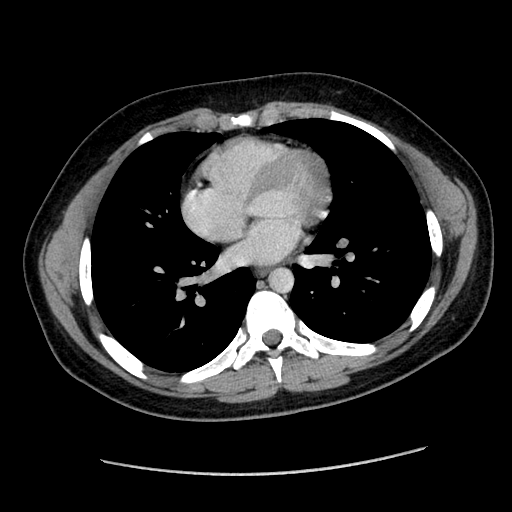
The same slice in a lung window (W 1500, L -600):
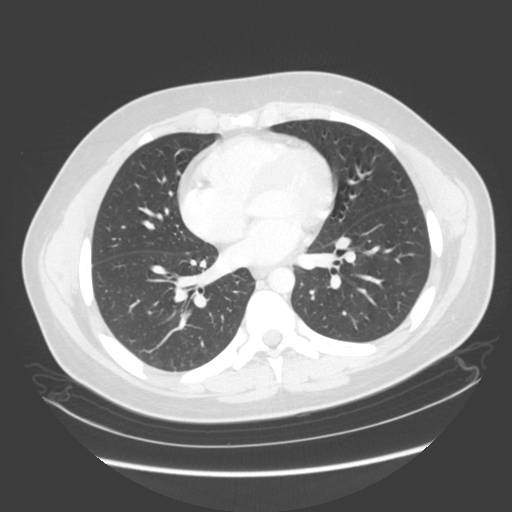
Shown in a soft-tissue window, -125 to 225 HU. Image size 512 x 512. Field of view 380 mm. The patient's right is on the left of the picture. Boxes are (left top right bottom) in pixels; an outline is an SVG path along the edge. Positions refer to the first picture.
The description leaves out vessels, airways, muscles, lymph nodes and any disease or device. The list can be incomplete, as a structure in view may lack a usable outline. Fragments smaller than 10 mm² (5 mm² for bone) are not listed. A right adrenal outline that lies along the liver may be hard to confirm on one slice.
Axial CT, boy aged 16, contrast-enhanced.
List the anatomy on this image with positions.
[{"structure": "right lung", "location": ["outline M175 132H214L219 138L190 161L181 174L177 189L183 223L198 238L212 244L217 249V256L209 266L203 259L199 263L200 273L181 275L173 283L174 300L181 302L188 296L189 289H193V302L202 308L207 300L199 289L239 268H246L255 280V288L232 339L212 359L186 371L159 369L145 363L125 347L102 318L92 286V232L98 209L112 179L139 147Z with a hole M141 207H146L153 215L147 214L140 209Z with a hole M145 221L154 227L147 228L143 224Z with a hole M154 265L162 266L166 272L155 273L151 269Z with a hole M182 313L189 314L186 324L168 335L179 324Z"], "area": "127.7 cm²"},
{"structure": "heart", "location": ["outline M244 133L268 134L304 144L321 157L331 180L330 202L312 232L294 252L274 263H255L228 253L199 237L182 219V201L197 163L220 142Z"], "area": "82.2 cm²"},
{"structure": "esophagus", "location": ["(253 268 265 278)"]},
{"structure": "spinal canal", "location": ["(262 329 280 344)"]},
{"structure": "left lung", "location": ["outline M311 118L350 124L385 146L406 171L425 217L431 250L427 280L406 317L392 331L372 341L327 337L310 328L290 302L296 281L295 266L306 270L337 268L335 261L344 259L352 263L356 258L348 247L350 240L344 236L335 242V248L344 251L340 256L335 250L332 253L307 251L332 210L336 193L332 174L326 160L309 143L276 133L270 128L291 120Z with a hole M376 245L378 250L370 254L368 252Z with a hole M336 273L340 277V286L332 288L329 280Z with a hole M363 275H371L380 282L376 284L365 280Z"], "area": "114.7 cm²"},
{"structure": "bones", "location": ["(79 240 92 302)", "outline M101 336L113 339L134 356L140 362V371L145 376L142 378L134 375L121 366L104 347L101 341Z", "(140 133 151 142)", "outline M262 291L272 292L283 300L293 315L294 332L308 342L310 339L300 331V322L326 338L352 344H369L373 351L361 356H351L317 350V357H312L290 345L279 349L283 334L272 327L261 337L268 348L255 350L238 368H235L232 362L218 373L202 380L184 381L182 378L188 372L207 364L219 355L241 329L245 339L235 350L237 354L240 352L250 338L246 319L248 306L252 297Z", "(231 115 250 125)", "(270 357 282 381)", "outline M332 112L358 120L375 128L381 132L391 142L393 146L390 147L377 137L357 125L347 121L331 118Z", "outline M430 288H433L434 295L429 309L420 323L416 327L411 329L413 323L411 316L412 310L421 296Z", "(427 212 442 254)"]},
{"structure": "skin surface", "location": ["outline M290 72L332 74L383 92L431 127L474 169L487 193L493 222L491 288L474 328L453 349L395 383L334 405L275 417L239 421L168 419L121 405L80 382L64 369L48 345L28 294L23 267L24 246L32 222L65 163L100 123L135 100L183 86Z"]}]